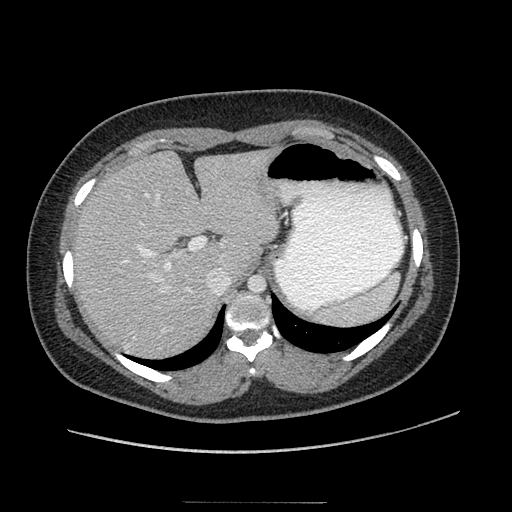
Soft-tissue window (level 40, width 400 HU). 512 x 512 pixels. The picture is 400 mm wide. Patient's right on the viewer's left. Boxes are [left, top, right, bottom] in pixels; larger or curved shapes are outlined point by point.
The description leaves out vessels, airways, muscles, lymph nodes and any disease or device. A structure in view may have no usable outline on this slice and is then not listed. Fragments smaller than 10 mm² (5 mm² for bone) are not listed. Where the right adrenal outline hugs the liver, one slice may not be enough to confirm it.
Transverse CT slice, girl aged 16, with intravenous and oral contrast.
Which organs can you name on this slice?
Spinal canal, right lung, left lung, liver, spleen and stomach.
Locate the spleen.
Outline 396,272 400,273 397,290 388,306 377,317 363,323 342,326 324,322 313,316 313,314 317,312 370,292.
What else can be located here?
Spinal canal: outline 246,329 254,330 257,333 258,336 253,342 248,343 241,338 242,331
Right lung: outline 220,314 223,317 223,323 221,326 221,335 219,337 219,341 215,348 199,362 188,367 182,367 180,369 155,369 144,364 143,362 146,360 165,360 167,358 173,358 175,356 187,352 200,343 208,335
Left lung: outline 273,298 276,298 285,309 297,318 320,326 356,328 382,319 384,321 378,329 345,349 338,351 310,351 295,345 280,332 272,312
Liver: outline 269,148 275,150 261,169 258,185 266,206 277,217 277,231 263,246 251,272 226,292 205,335 186,350 164,358 144,358 119,349 88,313 76,278 76,231 90,193 120,168 157,152 173,150 200,196 194,168 198,157
Stomach: outline 302,141 327,146 376,170 389,188 405,244 399,262 375,286 315,311 302,311 289,304 274,281 272,256 290,227 290,210 294,204 270,204 262,190 262,175 270,159 283,147
Bones: outline 67,252 71,254 73,263 73,277 70,285 68,285 64,277 63,270 63,260; outline 91,180 94,181 91,189 83,200 77,205 74,201 77,193 83,185; outline 119,355 128,360 150,368 160,374 167,375 170,378 167,381 158,382 141,376 127,368 118,358; [227, 319, 255, 329]; outline 264,332 266,332 272,337 272,342 266,348 260,350 251,361 242,353 231,350 227,345 227,341 233,336 235,336 241,341 244,346 254,346 258,343 258,340; [250, 368, 254, 373]; [274, 328, 277, 335]; outline 386,325 388,326 387,331 374,346 353,359 344,359 364,340; outline 376,157 387,160 398,172 400,177 399,179 392,177 385,171 375,159; outline 415,230 419,232 422,241 422,256 418,265 416,264 413,258 412,239 413,232
Skin surface: outline 274,88 329,92 370,106 404,131 438,173 457,223 459,277 449,321 432,355 405,381 369,399 313,415 241,423 196,423 174,419 102,397 68,380 50,360 38,338 26,287 26,251 32,218 58,166 90,130 129,108 189,94